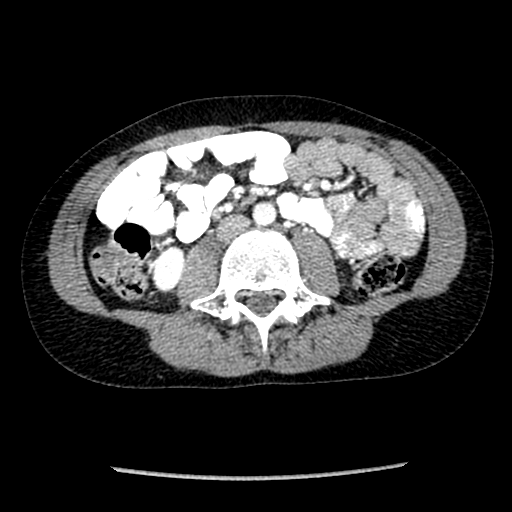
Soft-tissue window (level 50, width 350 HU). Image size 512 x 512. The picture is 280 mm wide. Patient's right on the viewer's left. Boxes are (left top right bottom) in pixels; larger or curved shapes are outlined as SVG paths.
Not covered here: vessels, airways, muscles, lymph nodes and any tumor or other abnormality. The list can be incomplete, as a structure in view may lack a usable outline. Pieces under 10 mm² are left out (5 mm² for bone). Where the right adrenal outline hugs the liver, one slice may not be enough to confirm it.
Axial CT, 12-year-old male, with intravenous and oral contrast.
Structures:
- Small bowel: outline M254 131L280 135L289 144L291 154L302 142L328 136L339 144L354 143L382 156L393 166L396 176L409 182L421 202L425 221L417 253L410 257L384 248L362 259L340 257L327 237L305 222L286 219L280 214L276 204L279 194L308 195L290 178L274 184L252 181L248 176L254 167L255 156L224 164L208 148L188 169L168 158L159 179V190L171 202L175 218L186 207L172 192L164 189L165 185L179 181L205 186L213 176L222 172L234 180L229 191L214 205L206 229L192 241L180 240L174 227L165 233L155 234L133 220L108 227L97 216L96 205L105 189L123 170L143 156L208 138Z
- Large bowel: outline M92 220L107 229L124 223H135L149 233L151 245L143 263L147 287L138 300L125 299L110 286L106 288L101 286L94 278L87 250L88 229Z; outline M383 252H390L405 262L407 265V272L403 281L399 285L381 293L368 297H360L352 287V279L363 266Z
- Right kidney: outline M172 247L180 249L183 254L181 271L176 283L170 289L160 290L156 287L153 280L154 265L158 257L165 250Z
- Bone: outline M253 230L281 234L295 252L303 284L312 293L329 300L327 304L315 303L297 316L295 322L279 315L267 330L265 349L257 326L242 312L238 313L239 317L233 323L230 316L222 319L191 306L194 300L216 290L227 250L236 238Z with a hole M242 288H279L286 296L268 315L259 317L234 299V294Z
- Body surface (skin): outline M246 94L312 96L355 108L423 138L467 176L479 194L489 220L493 269L481 318L455 352L430 367L393 377L217 389H142L105 385L72 373L47 353L27 314L20 267L28 224L50 186L92 146L149 114L189 100Z